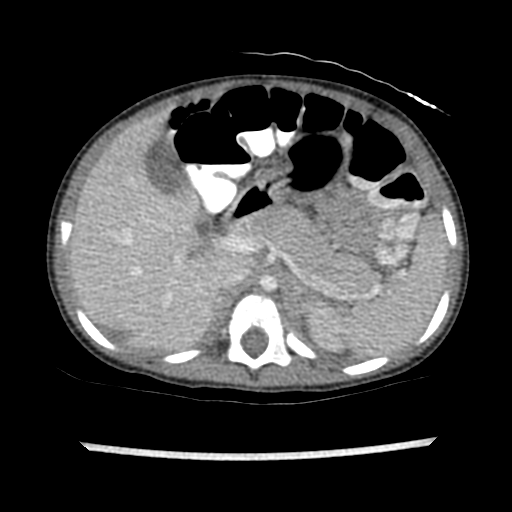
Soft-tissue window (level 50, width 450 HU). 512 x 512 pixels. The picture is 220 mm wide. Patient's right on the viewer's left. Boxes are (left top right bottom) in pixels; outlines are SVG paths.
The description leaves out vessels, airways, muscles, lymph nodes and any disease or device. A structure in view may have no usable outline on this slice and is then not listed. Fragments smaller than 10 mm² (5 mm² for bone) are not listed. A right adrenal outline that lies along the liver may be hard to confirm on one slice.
Pediatric CT, axial slice, girl, younger than 2 years, IV and oral contrast given.
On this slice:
| Label | Position |
|---|---|
| Spinal canal | (241 326 267 355) |
| Liver | outline M155 114H162L163 123L161 134L145 153L147 181L169 196L175 197L187 190L196 197L200 214L192 221L191 229L199 239L237 246L252 256L247 265L232 269L225 275L211 324L200 339L186 347L136 345L126 334L96 322L84 309L73 266L78 205L85 184L114 141L133 125Z |
| Gallbladder | (146 140 185 193); (193 219 210 239) |
| Spleen | outline M431 212L440 217L445 245L443 288L433 315L419 337L408 347L369 359L355 356L344 333L340 309L367 302L387 285L394 274L407 266L421 222Z |
| Stomach | outline M311 133H331L337 136L344 147L345 172L333 189L323 197L309 201L280 199L261 179L262 174L291 142Z |
| Pancreas | outline M283 205L297 206L308 214L321 236L334 249L365 260L373 272V286L361 293H340L299 268L268 239L250 231L252 222Z |
| Duodenum | outline M259 180L265 183L281 200L280 205L243 227L232 230L223 229L221 226L223 216L231 208L242 192Z |
| Small intestine | outline M257 85L320 93L343 101L380 123L405 148L428 197L426 207L390 215L381 224L377 244L370 251L346 253L330 244L317 230L308 204L323 198L343 179L347 156L338 134L314 131L295 137L262 173L264 182L259 179L245 188L220 221L189 185L179 158L163 140L164 119L169 111L182 104Z |
| Large intestine | (374 213 418 265) |
| Left kidney | (306 303 344 351) |
| Bones | (61 222 71 243); outline M80 311L113 346V348L105 347L98 343L84 329L78 317V312Z; (166 350 197 363); outline M250 295L259 296L262 299L268 298L274 303L282 327L285 351L291 358L286 365L269 361L257 367H251L241 361H232L228 357L232 344L229 331L232 315L237 305Z with a hole M252 323L262 327L269 338L265 351L256 359L251 358L239 344L241 335Z; (286 332 314 357); (344 357 386 374); outline M445 293H447L448 303L443 318L435 330L423 341H420V338L425 333L433 317L441 297Z; (442 209 456 244) |
| Skin surface | outline M244 75L333 82L378 96L398 108L419 129L443 163L459 198L467 230V285L457 316L445 338L428 357L408 371L373 383L323 393L270 395L192 389L122 371L101 361L72 334L64 321L48 279L46 238L56 193L74 157L109 120L149 96L202 80Z |